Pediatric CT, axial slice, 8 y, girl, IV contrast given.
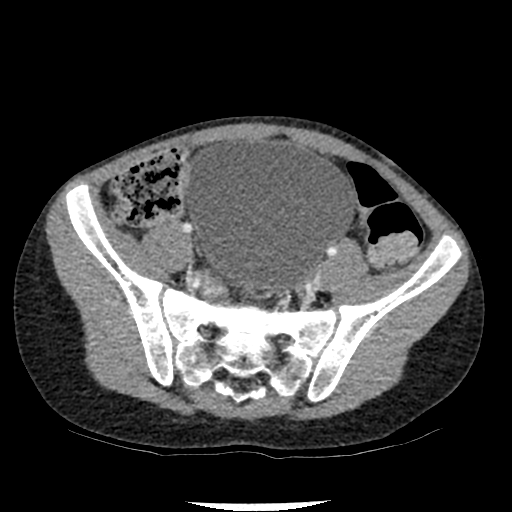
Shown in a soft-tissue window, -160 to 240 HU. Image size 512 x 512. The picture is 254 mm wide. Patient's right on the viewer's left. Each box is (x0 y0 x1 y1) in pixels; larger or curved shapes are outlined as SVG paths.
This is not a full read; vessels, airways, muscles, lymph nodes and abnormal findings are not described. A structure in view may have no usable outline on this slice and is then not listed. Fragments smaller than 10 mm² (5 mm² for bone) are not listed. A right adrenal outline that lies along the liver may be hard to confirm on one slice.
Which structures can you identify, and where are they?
- Large intestine: outline M177 145L186 146L190 153L184 173L185 213L140 228H128L114 223L106 205L108 180L131 164Z; outline M206 267L225 284L229 292L227 296L218 299H208L202 296L199 290V285L203 271Z; outline M349 159L374 166L405 198L419 218L425 231V241L407 263L385 272L377 271L369 263L356 193L344 167Z
- Urinary bladder: outline M242 139L286 140L305 146L334 163L351 183L355 197L351 223L340 238L326 247L313 275L299 288L241 287L226 280L208 264L193 227L186 196V177L192 158L215 142Z
- Bones: outline M80 185L87 186L96 219L118 257L138 275L162 285L158 303L172 344V379L169 384L158 381L150 371L137 324L119 282L87 248L71 222L66 195Z; outline M167 289L216 307H251L266 313L331 310L335 321L330 336L317 354L306 355L311 360L306 376L305 360L295 357L287 349L295 343L290 334L267 333L263 337L266 348L260 350L257 358L260 363L252 359V354L242 351L227 361L224 356L230 351L219 341L228 329L214 321L200 323L196 327L195 331L202 338L185 346L179 354L178 359L184 366L182 370L176 364L180 342L170 330L164 315L163 297Z; (184 369 211 385); (216 383 233 395); outline M222 363L240 371L252 370L263 365L268 371L265 369H260L253 373L249 372L242 375L230 371L223 365H219Z; (235 388 265 401); (271 377 299 395); outline M444 236H449L459 248L461 253L457 260L437 281L384 314L360 341L329 394L315 401L310 399L308 391L316 366L341 320L340 306L365 305L395 291L422 266Z
- Skin surface: outline M249 115L295 116L339 128L397 165L452 216L471 246L483 286V328L471 367L446 398L398 432L379 441L346 448L321 451H280L245 446L164 449L111 439L74 425L55 411L40 392L24 363L15 335V274L38 216L68 179L101 160L189 124Z